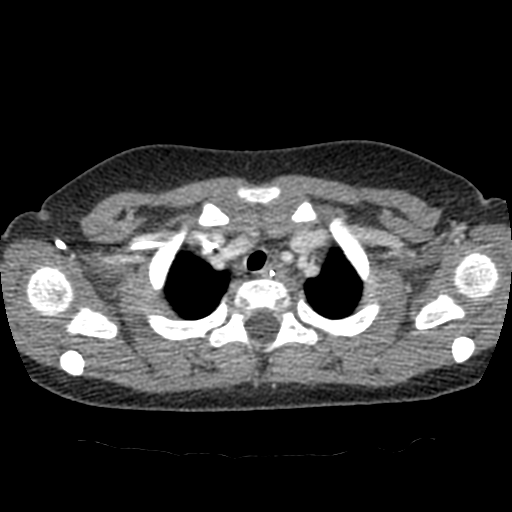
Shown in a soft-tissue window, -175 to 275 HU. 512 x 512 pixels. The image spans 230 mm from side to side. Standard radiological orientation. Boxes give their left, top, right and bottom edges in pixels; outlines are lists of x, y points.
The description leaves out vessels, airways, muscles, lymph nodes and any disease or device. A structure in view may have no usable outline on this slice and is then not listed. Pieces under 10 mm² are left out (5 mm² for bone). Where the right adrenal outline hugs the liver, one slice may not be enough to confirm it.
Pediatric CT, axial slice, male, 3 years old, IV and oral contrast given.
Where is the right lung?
Outline (184, 254) (189, 254) (200, 260) (214, 272) (224, 274) (227, 279) (226, 286) (216, 304) (205, 314) (198, 317) (187, 317) (179, 312) (168, 295) (167, 288) (172, 269) (176, 261).
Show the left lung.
At left=306, top=255, right=359, bottom=316.
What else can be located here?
Spinal canal: left=247, top=312, right=277, bottom=341
Esophagus: left=264, top=263, right=285, bottom=280
Bones: left=27, top=267, right=72, bottom=314; left=60, top=350, right=84, bottom=374; left=67, top=308, right=116, bottom=338; outline (182, 231) (184, 231) (185, 234) (169, 264) (163, 283) (160, 288) (154, 289) (149, 278) (149, 265) (153, 257) (164, 243); outline (222, 302) (227, 308) (223, 322) (207, 330) (203, 336) (172, 340) (155, 331) (149, 321) (149, 316) (151, 315) (160, 315) (171, 320) (179, 321) (200, 320) (213, 313); left=198, top=203, right=228, bottom=226; outline (234, 313) (237, 313) (242, 318) (243, 327) (246, 332) (248, 342) (246, 343) (242, 341) (229, 341) (219, 346) (212, 345) (209, 339) (211, 334) (224, 326) (231, 319) (232, 314); left=237, top=281, right=291, bottom=309; left=238, top=187, right=279, bottom=202; outline (288, 312) (293, 314) (293, 318) (304, 328) (308, 330) (313, 330) (317, 336) (317, 339) (314, 343) (301, 343) (296, 341) (286, 342) (269, 349) (269, 347) (275, 341) (280, 325); left=292, top=202, right=315, bottom=222; outline (300, 300) (302, 300) (319, 316) (328, 320) (342, 320) (352, 316) (369, 304) (376, 304) (379, 307) (375, 317) (364, 330) (352, 336) (334, 335) (301, 319) (297, 308) (298, 302); outline (336, 219) (339, 219) (341, 224) (352, 235) (356, 237) (360, 247) (366, 255) (369, 267) (367, 279) (362, 278) (342, 247) (333, 236) (330, 230) (330, 224); outline (440, 295) (446, 295) (456, 305) (459, 306) (464, 312) (463, 316) (460, 318) (449, 319) (433, 327) (421, 330) (418, 329) (416, 327) (416, 317) (426, 305) (435, 300); left=452, top=336, right=474, bottom=362; left=454, top=253, right=497, bottom=297
Skin surface: outline (338, 140) (376, 141) (413, 152) (463, 177) (510, 211) (510, 304) (490, 356) (473, 383) (452, 393) (408, 402) (179, 412) (88, 405) (57, 395) (34, 379) (20, 354) (1, 304) (1, 230) (13, 220) (38, 206) (92, 166) (139, 146) (179, 144) (258, 150)